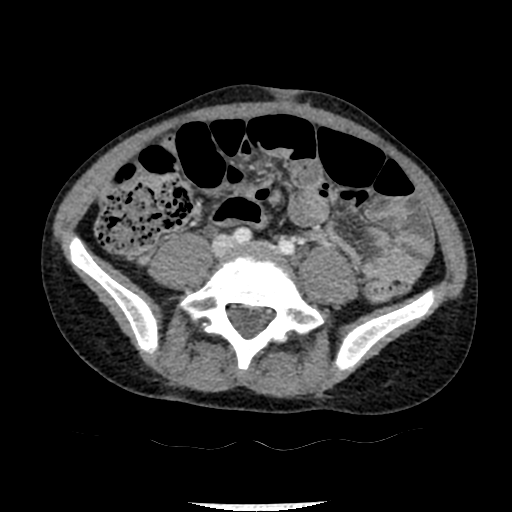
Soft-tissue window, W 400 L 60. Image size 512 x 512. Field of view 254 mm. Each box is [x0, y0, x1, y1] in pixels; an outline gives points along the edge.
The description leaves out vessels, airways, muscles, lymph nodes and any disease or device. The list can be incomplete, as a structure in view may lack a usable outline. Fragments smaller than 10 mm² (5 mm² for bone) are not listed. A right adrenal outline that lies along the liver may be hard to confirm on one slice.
Pediatric CT, axial slice, 8-year-old girl, IV contrast given.
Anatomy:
The small intestine is at outline 269,112 292,113 313,123 317,161 325,178 336,187 369,188 390,156 399,163 429,212 434,235 433,256 415,283 399,277 363,277 361,269 372,247 363,219 343,203 331,202 330,214 317,225 296,225 287,214 287,204 297,188 279,158 255,155 250,160 248,178 215,199 204,197 186,180 175,149 175,132 181,123. Large intestine: outline 167,133 173,133 173,148 181,175 201,198 201,211 179,228 163,233 155,246 140,255 119,257 103,252 94,240 92,229 99,193 130,157; outline 257,179 274,181 280,187 282,193 273,218 264,230 257,233 243,223 228,227 218,227 209,220 208,217 211,211 226,195 240,185; outline 319,124 362,138 385,151 386,159 369,186 340,186 326,176 317,154 316,127; [362, 279, 411, 305]. The bones are at outline 74,238 80,241 91,258 105,273 142,299 147,305 155,320 157,335 157,344 151,352 141,348 138,344 129,320 114,298 99,282 71,260 70,244; outline 239,257 248,257 256,262 268,261 279,268 293,283 301,299 323,320 304,332 289,329 282,340 270,338 252,356 245,369 238,367 236,351 224,336 206,331 211,320 204,315 195,318 181,305 189,294 203,288 224,264 with a hole 229,302 269,306 277,313 263,331 247,340 227,318 224,307; outline 430,291 433,294 433,301 423,315 411,319 386,333 352,366 341,369 337,365 336,361 344,339 355,328 371,319 402,308. Skin surface: outline 239,84 311,90 349,102 418,157 439,179 457,206 475,255 475,326 461,366 443,388 425,401 393,413 361,415 322,410 265,413 155,399 130,392 104,378 78,356 61,334 44,293 40,255 46,219 64,184 91,155 123,132 204,93.